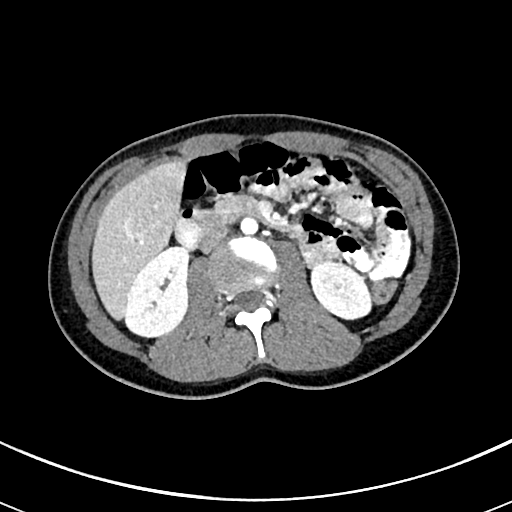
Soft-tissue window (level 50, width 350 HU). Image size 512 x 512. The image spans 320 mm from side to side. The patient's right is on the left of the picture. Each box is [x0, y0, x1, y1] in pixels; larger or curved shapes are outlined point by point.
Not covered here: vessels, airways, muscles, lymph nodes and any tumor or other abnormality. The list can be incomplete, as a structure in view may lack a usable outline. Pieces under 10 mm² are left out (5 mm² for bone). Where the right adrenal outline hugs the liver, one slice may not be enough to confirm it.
CT, axial slice, 16 y, girl, contrast given.
On this slice:
[{"structure": "spinal canal", "location": ["[234, 291, 262, 311]"]},
{"structure": "liver", "location": ["outline 180,160 188,163 169,239 135,276 127,291 123,316 116,320 102,302 94,280 92,252 98,222 107,204 124,186 153,168"]},
{"structure": "pancreas", "location": ["[214, 195, 257, 212]"]},
{"structure": "duodenum", "location": ["outline 187,207 192,207 197,210 210,209 220,214 239,210 256,210 271,224 279,226 298,224 301,226 302,231 299,233 279,231 260,221 255,216 245,214 233,222 214,222 202,233 197,245 192,250 189,250 175,237 175,227 178,215 183,208"]},
{"structure": "small intestine", "location": ["outline 301,154 324,160 335,156 346,158 371,173 396,195 410,233 410,256 400,279 372,283 341,257 319,261 308,269 296,239 304,228 300,223 290,222 290,218 302,210 309,210 336,227 351,229 363,246 376,242 378,237 340,216 332,198 319,190 294,189 291,198 284,203 246,190 246,184 260,173 279,169 297,160"]},
{"structure": "large intestine", "location": ["outline 261,141 269,141 296,152 298,157 280,167 269,168 258,173 237,192 225,192 192,202 182,200 184,176 191,160 197,156", "[371, 280, 399, 305]"]},
{"structure": "right kidney", "location": ["outline 171,247 183,248 188,254 185,313 178,325 164,335 156,337 138,335 126,324 128,293 143,268 154,257"]},
{"structure": "left kidney", "location": ["outline 321,262 339,262 360,275 371,298 371,310 367,315 359,319 345,319 331,313 319,302 312,289 311,274 315,266"]},
{"structure": "skeleton", "location": ["outline 247,236 262,241 269,247 275,258 276,267 274,270 269,271 264,265 258,264 253,260 248,260 236,255 231,248 229,242 233,239 243,238", "outline 260,307 264,307 270,312 270,318 262,323 260,329 260,337 264,350 263,357 260,357 258,355 256,339 251,330 245,324 237,324 235,322 235,318 239,312 245,311 248,313 253,313", "[254, 277, 264, 283]"]},
{"structure": "outer skin contour", "location": ["outline 263,112 306,116 369,132 398,147 426,173 449,211 457,238 459,275 447,311 430,333 405,356 372,375 338,387 302,389 264,382 220,397 179,399 149,393 106,375 67,339 50,304 48,262 52,240 64,210 85,180 107,158 128,144 204,118"]}]